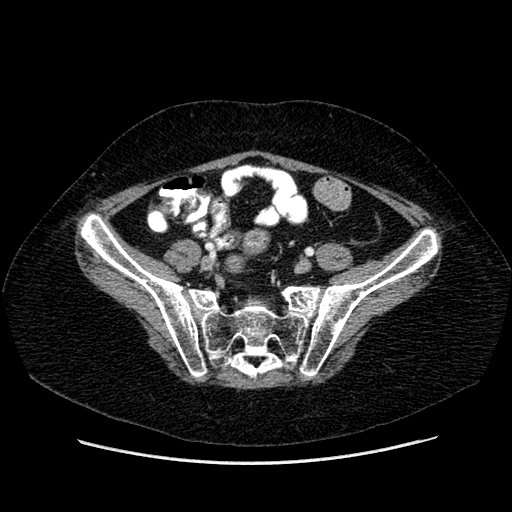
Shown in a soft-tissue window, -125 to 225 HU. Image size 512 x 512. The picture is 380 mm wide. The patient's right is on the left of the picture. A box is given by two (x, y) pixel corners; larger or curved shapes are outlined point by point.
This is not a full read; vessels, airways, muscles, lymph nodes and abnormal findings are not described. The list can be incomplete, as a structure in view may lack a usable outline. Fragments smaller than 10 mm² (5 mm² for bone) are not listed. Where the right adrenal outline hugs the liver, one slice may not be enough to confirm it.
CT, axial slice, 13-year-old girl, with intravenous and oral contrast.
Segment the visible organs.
Large intestine: outline (192, 173) (205, 176) (210, 188) (227, 198) (229, 221) (240, 234) (240, 241) (235, 247) (223, 249) (207, 238) (197, 239) (182, 222) (169, 223) (164, 232) (154, 231) (148, 225) (146, 209) (157, 189) (172, 178); outline (254, 228) (263, 228) (268, 232) (270, 238) (269, 246) (261, 253) (247, 260) (239, 271) (228, 272) (222, 264) (224, 256) (226, 254) (233, 252) (239, 253) (241, 251) (242, 241) (245, 235); outline (323, 176) (334, 176) (340, 178) (349, 186) (351, 193) (351, 204) (348, 207) (340, 210) (335, 210) (324, 205) (315, 197) (313, 191) (314, 185) (317, 180)
Small intestine: outline (248, 165) (266, 166) (286, 172) (291, 177) (296, 189) (305, 198) (308, 209) (306, 220) (303, 223) (298, 223) (282, 217) (273, 227) (254, 221) (253, 218) (271, 203) (275, 189) (269, 183) (257, 178) (244, 181) (233, 195) (225, 191) (222, 186) (222, 178) (227, 171)
Skeleton: outline (91, 215) (97, 216) (102, 221) (122, 249) (140, 267) (156, 277) (181, 287) (180, 293) (189, 307) (197, 330) (198, 348) (207, 370) (204, 374) (195, 376) (189, 370) (154, 297) (138, 281) (104, 259) (82, 235) (82, 228); outline (290, 286) (319, 289) (315, 307) (301, 333) (301, 343) (297, 349) (299, 354) (294, 361) (287, 360) (288, 356) (274, 337) (267, 340) (265, 351) (273, 354) (281, 365) (258, 371) (255, 375) (241, 371) (229, 359) (241, 353) (245, 363) (258, 368) (269, 357) (266, 354) (248, 354) (244, 339) (238, 335) (221, 354) (210, 356) (205, 347) (205, 331) (202, 328) (202, 319) (210, 310) (198, 307) (190, 290) (212, 292) (223, 315) (233, 314) (248, 306) (260, 306) (282, 316) (289, 307) (282, 293); outline (424, 230) (430, 230) (435, 235) (437, 250) (414, 270) (365, 295) (350, 312) (321, 367) (312, 375) (302, 372) (300, 368) (312, 340) (312, 329) (326, 290) (334, 285) (360, 283) (379, 273)
Outer skin contour: outline (201, 100) (253, 103) (313, 100) (334, 104) (389, 126) (435, 164) (511, 267) (510, 292) (499, 332) (487, 363) (474, 384) (411, 417) (357, 435) (292, 447) (236, 448) (183, 441) (110, 419) (50, 391) (32, 377) (18, 349) (2, 296) (2, 282) (19, 247) (62, 193) (120, 135) (160, 110)